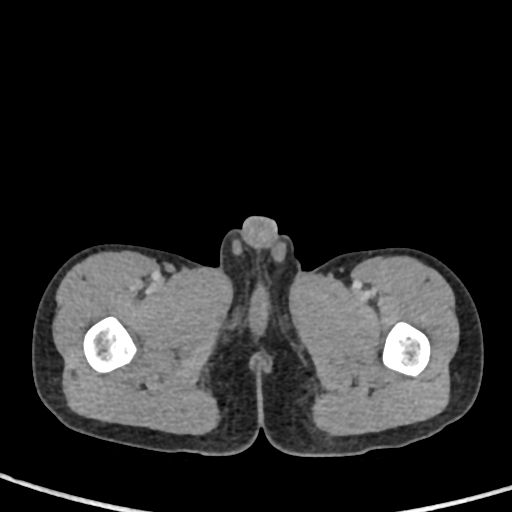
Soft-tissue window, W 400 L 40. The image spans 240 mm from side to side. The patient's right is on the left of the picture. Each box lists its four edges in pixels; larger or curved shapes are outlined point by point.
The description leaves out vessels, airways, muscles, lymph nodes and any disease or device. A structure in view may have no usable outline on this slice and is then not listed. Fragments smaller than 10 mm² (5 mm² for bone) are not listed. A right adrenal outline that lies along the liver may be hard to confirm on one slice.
CT, axial slice, 7 y, male, with contrast.
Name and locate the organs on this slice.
[{"structure": "gonad (testis)", "location": ["left=272, top=242, right=285, bottom=259"]},
{"structure": "bones", "location": ["left=83, top=317, right=136, bottom=372", "left=383, top=322, right=430, bottom=376"]},
{"structure": "skin surface", "location": ["outline (258, 217) (272, 222) (287, 237) (300, 259) (310, 265) (351, 252) (408, 248) (428, 254) (449, 268) (469, 293) (481, 326) (481, 381) (469, 408) (448, 426) (421, 441) (344, 457) (302, 457) (263, 442) (225, 456) (152, 451) (75, 431) (48, 409) (33, 377) (34, 321) (49, 282) (70, 258) (94, 246) (127, 244) (206, 262) (217, 254) (230, 232) (245, 221)"]}]